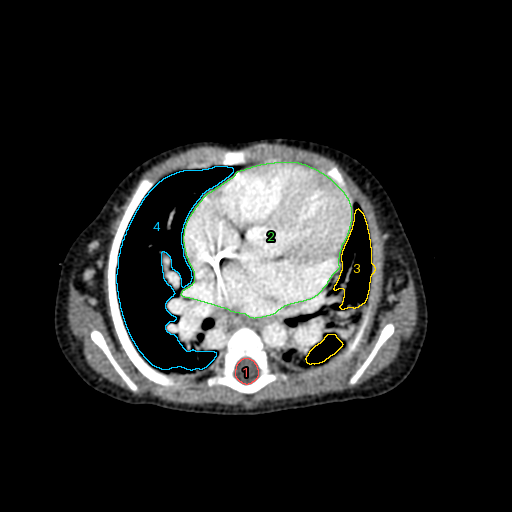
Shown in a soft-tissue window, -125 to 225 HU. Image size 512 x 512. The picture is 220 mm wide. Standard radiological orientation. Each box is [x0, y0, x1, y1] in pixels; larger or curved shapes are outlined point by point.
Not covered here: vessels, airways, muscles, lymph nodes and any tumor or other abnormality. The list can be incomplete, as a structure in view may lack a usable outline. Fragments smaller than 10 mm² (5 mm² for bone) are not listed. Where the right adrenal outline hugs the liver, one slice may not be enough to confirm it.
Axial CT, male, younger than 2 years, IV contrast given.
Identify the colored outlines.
1: spinal canal
2: heart
3: left lung
4: right lung
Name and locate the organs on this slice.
| Organ or tissue | Where |
|---|---|
| Right lung | outline 214,166 232,167 233,172 202,194 183,225 181,243 191,270 190,283 181,286 179,274 172,269 170,257 163,251 161,264 163,277 175,293 165,304 176,317 165,326 166,330 174,334 187,351 214,351 216,356 202,369 190,370 180,366 161,369 143,356 126,327 116,283 120,247 136,210 159,181 179,171; about 20.9 cm² on this slice |
| Heart | outline 274,162 298,162 314,168 330,178 348,198 351,222 339,253 339,268 314,297 285,305 262,317 249,317 182,296 182,290 194,281 183,235 195,207 207,193 237,171; about 37.2 cm² on this slice |
| Spinal canal | [235, 358, 258, 384] |
| Esophagus | [237, 316, 250, 327] |
| Left lung | outline 327,334 335,334 342,342 342,346 334,354 322,362 314,364 307,363 305,358 309,351 319,343; outline 358,208 363,213 367,224 371,247 371,262 375,270 370,277 369,290 365,302 355,308 341,309 339,306 343,300 344,290 342,288 334,290 333,288 342,269 342,250 352,228 355,210; about 5.8 cm² on this slice |
| Skeleton | outline 94,331 97,331 101,334 111,356 125,375 136,387 134,390 129,386 116,370 104,351 91,338 91,334; outline 145,180 151,185 140,199 127,222 117,249 114,268 115,298 123,328 131,345 145,364 171,382 167,385 158,383 144,375 130,359 116,331 109,301 108,268 112,245 128,206 140,185; outline 242,328 251,330 259,338 262,344 261,349 265,353 267,373 273,375 275,379 258,390 250,393 238,391 221,383 211,386 208,385 208,380 211,378 217,376 224,377 225,358 228,352 227,343 230,338 with a hole 243,355 252,357 263,371 257,380 252,384 245,386 238,382 231,374 235,362; [223, 153, 243, 163]; [328, 168, 342, 183]; outline 388,324 391,324 393,326 392,334 379,347 370,362 357,379 352,383 351,379 366,361 374,349 382,330 |
| Outer skin contour | outline 272,138 305,140 337,149 362,164 387,193 413,250 426,301 425,336 409,373 393,388 372,397 249,415 194,413 129,403 89,385 66,359 55,329 58,279 73,242 117,186 147,160 192,143 |